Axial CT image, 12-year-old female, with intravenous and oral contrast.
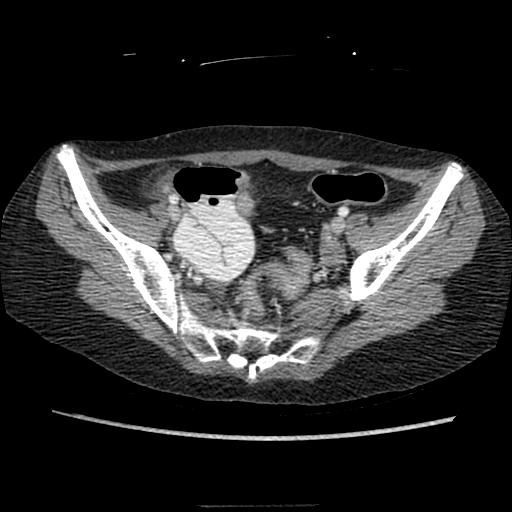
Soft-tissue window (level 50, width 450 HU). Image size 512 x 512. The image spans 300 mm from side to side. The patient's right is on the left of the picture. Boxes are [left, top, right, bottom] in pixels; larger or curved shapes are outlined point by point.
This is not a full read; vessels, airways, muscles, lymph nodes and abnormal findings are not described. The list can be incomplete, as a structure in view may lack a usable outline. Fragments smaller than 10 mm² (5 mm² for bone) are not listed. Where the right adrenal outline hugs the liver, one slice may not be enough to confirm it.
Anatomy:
The small intestine is at outline 166,164 235,167 249,176 255,204 249,221 255,237 255,254 248,266 223,287 205,282 172,243 171,237 182,213 178,195 172,192 153,200 146,192 151,172. The large intestine is at outline 287,245 305,251 311,258 312,268 306,291 298,298 287,301 280,295 270,280 260,279 257,282 257,290 264,308 264,315 256,320 243,318 239,308 239,293 243,281 256,266 264,262 279,261 286,264 288,262 282,248; [309, 171, 387, 205]; [319, 223, 346, 267]. Skeleton at outline 64,146 72,150 85,184 105,218 125,236 153,248 165,263 173,277 178,324 182,317 180,306 183,303 206,328 229,332 250,329 274,334 275,337 266,344 258,337 249,335 238,343 216,333 212,338 214,348 202,332 188,334 179,329 174,331 143,299 134,280 128,275 127,264 120,253 80,209 68,175 58,158; [197, 354, 219, 361]; [228, 354, 246, 367]; outline 308,338 315,340 317,343 315,345 301,345 291,351 287,356 288,358 291,357 297,360 304,360 303,362 291,361 288,359 285,361 277,361 271,366 263,369 256,366 255,375 253,377 250,376 250,366 252,364 255,364 262,357 271,354 275,356 281,356 283,354 286,354 295,344; outline 453,163 460,167 462,176 449,193 432,228 405,253 375,292 363,299 351,297 350,271 356,259 364,252 384,246 402,233 417,217 446,170. Outer skin contour at outline 223,124 309,126 336,130 402,146 445,152 468,164 510,215 510,299 493,344 464,367 405,391 331,405 262,405 230,400 202,401 137,385 48,341 10,314 1,300 1,213 47,150 67,140 138,141 179,130.